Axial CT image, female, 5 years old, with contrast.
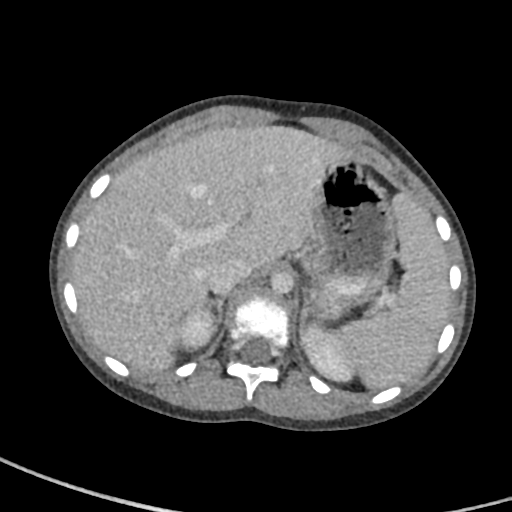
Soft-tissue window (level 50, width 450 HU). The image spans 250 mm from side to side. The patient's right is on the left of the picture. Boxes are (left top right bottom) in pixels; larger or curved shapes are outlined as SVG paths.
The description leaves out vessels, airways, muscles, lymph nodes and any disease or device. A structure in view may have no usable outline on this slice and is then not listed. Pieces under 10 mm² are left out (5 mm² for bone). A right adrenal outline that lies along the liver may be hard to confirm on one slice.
Anatomy:
The liver is at outline M253 126H275L305 132L347 148L366 161L335 160L318 170L313 188L315 215L300 244L265 265L253 267L228 261L218 263L210 270L203 302L185 313L177 323L172 360L164 369H140L98 349L87 335L73 282L74 258L88 214L113 179L136 160L202 134Z. Right kidney at (176 309 215 349). The right adrenal gland is at (206 298 223 324). Spinal canal: (241 338 270 364). Left adrenal gland: (300 302 308 337). The pancreas is at (303 238 319 276). Left kidney at (303 321 353 381). Stomach at outline M340 161L361 164L385 196L391 216L394 250L387 277L374 294L339 317L321 319L310 311V286L318 273L321 256L316 228L318 203L315 184L324 166Z. Spleen: outline M399 193L409 195L422 206L436 228L447 254L449 301L432 353L422 370L401 383L370 387L360 377L334 331L347 323L387 313L394 306L396 292L406 276L400 261L401 243L393 205L394 197Z. The bones are at (64 285 76 310); (66 225 78 245); (90 176 109 196); (106 358 127 375); (177 364 194 375); outline M232 364H244L253 368H273L277 372V377L272 381H261L255 387L251 394L248 395L244 381L240 377L233 375L228 371L229 366Z; (233 299 286 344); (311 377 328 393); (373 388 399 403); (436 218 449 239); (438 326 453 351); (450 267 460 288). The skin surface is at outline M226 95L333 104L369 118L411 153L455 212L473 261V319L465 345L447 376L411 409L380 423L330 431H300L249 421L207 423L183 420L152 411L113 392L85 367L72 349L54 308L49 279L52 239L68 200L103 157L146 125L187 104Z.